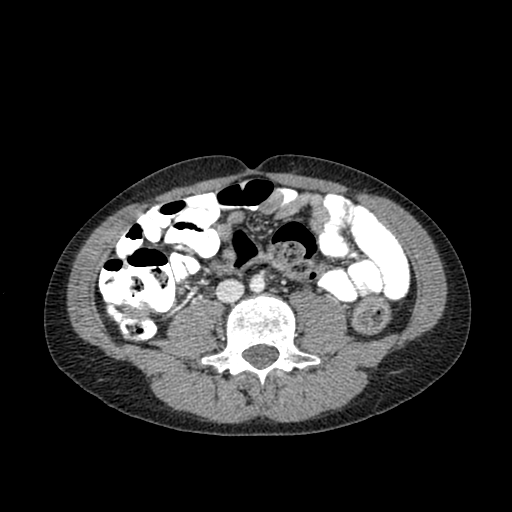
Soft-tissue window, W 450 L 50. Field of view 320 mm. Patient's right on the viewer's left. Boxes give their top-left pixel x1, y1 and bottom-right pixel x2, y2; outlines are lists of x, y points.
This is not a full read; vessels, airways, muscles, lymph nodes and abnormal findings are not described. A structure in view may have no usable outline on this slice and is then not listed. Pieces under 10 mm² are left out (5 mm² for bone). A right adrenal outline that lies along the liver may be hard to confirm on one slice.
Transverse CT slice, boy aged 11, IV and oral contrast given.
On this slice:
[{"structure": "small intestine", "location": ["outline [251, 178, 266, 178, 273, 181, 276, 188, 295, 190, 296, 198, 305, 193, 317, 193, 322, 197, 331, 193, 364, 205, 393, 233, 403, 248, 410, 272, 407, 294, 393, 300, 382, 293, 372, 293, 346, 303, 318, 287, 316, 282, 325, 272, 343, 268, 351, 262, 340, 257, 324, 257, 320, 253, 320, 235, 310, 225, 312, 214, 308, 205, 277, 220, 272, 217, 279, 209, 274, 212, 221, 209, 218, 219, 210, 226, 216, 231, 230, 214, 241, 211, 245, 216, 241, 223, 232, 227, 227, 242, 221, 240, 217, 252, 207, 258, 184, 243, 166, 244, 161, 239, 155, 243, 146, 238, 126, 255, 116, 252, 115, 246, 125, 230, 154, 206, 183, 196, 217, 191]", "x1=170 y1=252 x2=199 y2=281"]},
{"structure": "large intestine", "location": ["outline [145, 243, 164, 245, 169, 249, 175, 294, 169, 310, 153, 316, 152, 320, 157, 327, 155, 334, 147, 341, 132, 342, 122, 336, 108, 314, 98, 278, 107, 258, 129, 256]", "outline [289, 219, 303, 222, 318, 237, 319, 274, 316, 278, 311, 281, 293, 279, 269, 263, 251, 265, 242, 274, 232, 276, 216, 277, 213, 274, 210, 269, 211, 259, 228, 245, 232, 232, 237, 227, 243, 227, 260, 246, 265, 247, 270, 243, 275, 226]", "x1=351 y1=296 x2=391 y2=336"]},
{"structure": "bones", "location": ["outline [260, 296, 273, 297, 289, 307, 294, 318, 294, 346, 304, 354, 317, 357, 319, 363, 301, 368, 293, 366, 289, 371, 274, 367, 266, 374, 263, 383, 255, 372, 249, 370, 232, 374, 228, 368, 219, 371, 211, 363, 202, 363, 202, 358, 219, 354, 227, 346, 228, 317, 234, 307] with a hole [257, 343, 274, 345, 280, 353, 270, 366, 261, 370, 253, 367, 241, 356, 247, 347]"]},
{"structure": "skin surface", "location": ["outline [284, 154, 330, 160, 377, 178, 423, 211, 447, 238, 467, 279, 471, 317, 461, 353, 441, 376, 407, 401, 343, 427, 303, 435, 222, 436, 171, 429, 127, 415, 85, 390, 56, 364, 48, 349, 44, 330, 46, 292, 64, 249, 95, 213, 142, 178, 183, 160, 220, 155, 256, 165]"]}]